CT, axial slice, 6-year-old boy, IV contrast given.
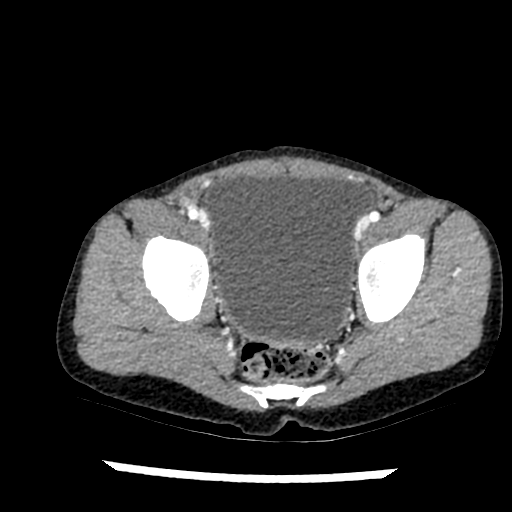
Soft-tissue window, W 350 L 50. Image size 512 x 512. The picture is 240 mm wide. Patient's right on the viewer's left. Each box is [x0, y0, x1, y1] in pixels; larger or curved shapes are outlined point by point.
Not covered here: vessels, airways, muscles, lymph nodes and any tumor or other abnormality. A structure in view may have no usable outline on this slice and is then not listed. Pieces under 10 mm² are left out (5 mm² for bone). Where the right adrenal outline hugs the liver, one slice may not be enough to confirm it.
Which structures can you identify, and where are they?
Urinary bladder: outline 233,173 338,176 362,181 374,188 376,202 360,217 354,229 349,318 343,331 333,340 299,345 250,337 235,329 225,318 214,281 210,220 199,193 216,178; 52.1 cm². Rectum at outline 245,339 308,348 320,346 331,356 331,366 328,373 317,382 253,383 244,378 238,367 238,349; 7.6 cm². Bones at outline 158,236 195,246 202,251 207,260 208,282 205,295 199,312 189,320 179,321 172,317 146,286 142,260 148,242; outline 276,384 294,385 304,389 316,386 324,386 325,388 322,391 312,394 301,405 297,405 298,398 296,396 280,399 267,397 265,399 267,403 266,407 260,405 259,402 251,394 241,389 242,386 261,388 269,385 273,386; outline 407,234 415,234 424,241 424,261 420,279 412,296 398,313 386,321 374,322 368,318 361,300 358,284 360,262 373,247. Skin surface at outline 273,146 301,146 355,160 453,202 484,224 499,254 503,303 495,343 485,365 475,377 427,403 360,427 323,432 288,427 268,435 251,435 124,403 83,385 69,374 57,349 58,315 76,256 95,222 132,194 200,164 237,151.